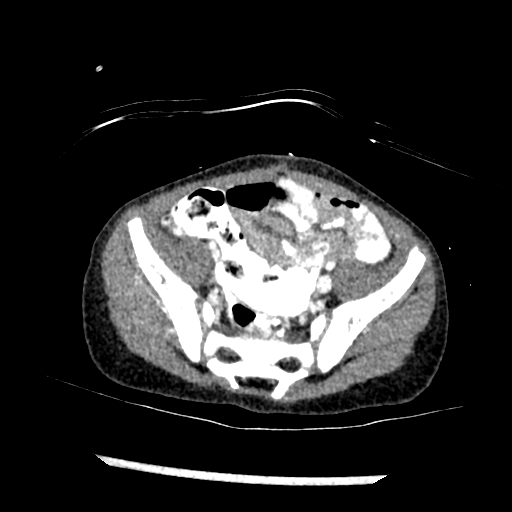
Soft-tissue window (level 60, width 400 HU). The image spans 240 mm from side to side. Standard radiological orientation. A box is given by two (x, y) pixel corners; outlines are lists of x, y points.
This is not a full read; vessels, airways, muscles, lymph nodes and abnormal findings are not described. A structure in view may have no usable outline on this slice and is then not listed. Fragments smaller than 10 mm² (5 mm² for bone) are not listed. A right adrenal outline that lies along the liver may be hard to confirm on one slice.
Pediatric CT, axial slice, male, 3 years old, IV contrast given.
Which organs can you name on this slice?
Large bowel and small bowel.
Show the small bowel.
Outline (276, 177) (290, 178) (325, 194) (366, 205) (387, 232) (392, 245) (390, 255) (377, 264) (333, 259) (312, 268) (298, 263) (291, 263) (285, 268) (264, 257) (250, 245) (243, 225) (232, 216) (225, 193) (232, 184); area 23.5 cm².
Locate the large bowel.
Outline (199, 185) (225, 191) (231, 217) (241, 226) (248, 244) (262, 258) (284, 270) (293, 265) (308, 270) (321, 266) (308, 309) (290, 319) (290, 330) (286, 335) (263, 338) (232, 328) (224, 310) (224, 294) (214, 279) (214, 265) (221, 255) (217, 244) (186, 232) (182, 237) (174, 236) (160, 227) (162, 215); area 22.3 cm².
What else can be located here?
- Bone: outline (135, 217) (141, 220) (144, 233) (160, 262) (178, 281) (197, 295) (194, 303) (202, 331) (198, 361) (190, 359) (183, 350) (166, 305) (138, 265) (127, 225); (201, 302)-(216, 326); outline (211, 331) (228, 338) (238, 338) (244, 342) (257, 342) (266, 346) (283, 344) (295, 346) (309, 343) (313, 353) (313, 362) (305, 369) (307, 375) (289, 385) (279, 398) (271, 395) (279, 381) (275, 378) (235, 375) (234, 379) (238, 386) (233, 388) (224, 377) (216, 375) (208, 367) (207, 362) (214, 357) (220, 362) (231, 364) (242, 358) (231, 348) (222, 345) (212, 355) (206, 355) (203, 347) with a hole (291, 355) (297, 357) (302, 363) (302, 367) (296, 372) (288, 373) (274, 365) (279, 359); (310, 314)-(326, 341); outline (415, 246) (425, 256) (425, 261) (411, 285) (399, 299) (367, 323) (338, 362) (328, 370) (322, 371) (317, 365) (317, 351) (333, 316) (333, 310) (348, 301) (363, 298) (383, 287) (404, 266) (410, 251)
- Body surface (skin): outline (254, 154) (302, 156) (339, 169) (412, 221) (433, 245) (445, 281) (447, 338) (433, 378) (414, 399) (398, 405) (330, 416) (264, 414) (131, 389) (109, 379) (95, 365) (84, 336) (82, 289) (92, 247) (107, 221) (123, 205) (150, 190) (216, 164)